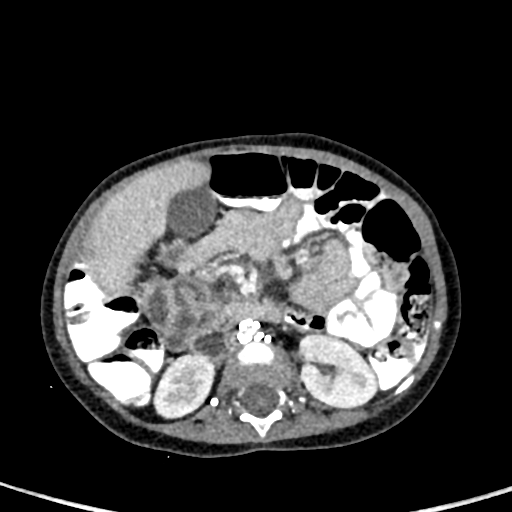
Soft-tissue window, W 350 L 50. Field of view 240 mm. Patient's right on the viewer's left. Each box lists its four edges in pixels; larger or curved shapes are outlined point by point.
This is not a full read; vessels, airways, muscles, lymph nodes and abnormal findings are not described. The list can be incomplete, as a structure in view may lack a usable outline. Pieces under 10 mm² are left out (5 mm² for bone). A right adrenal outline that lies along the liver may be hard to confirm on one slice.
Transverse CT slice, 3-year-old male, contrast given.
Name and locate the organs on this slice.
Large intestine: outline (76, 259) (86, 264) (106, 293) (135, 294) (144, 319) (163, 339) (164, 361) (146, 405) (128, 407) (120, 404) (92, 378) (72, 348) (64, 326) (63, 289) (68, 269); outline (250, 150) (308, 157) (360, 174) (390, 193) (414, 222) (431, 267) (432, 318) (422, 359) (393, 387) (385, 391) (379, 389) (378, 376) (367, 357) (369, 350) (393, 331) (398, 313) (396, 294) (382, 285) (378, 270) (362, 248) (361, 225) (371, 202) (343, 201) (337, 209) (320, 217) (316, 216) (310, 202) (293, 196) (268, 212) (228, 207) (207, 185) (208, 156). Liver at outline (185, 161) (203, 163) (206, 167) (205, 181) (180, 187) (166, 198) (162, 210) (163, 231) (147, 245) (134, 282) (123, 291) (107, 291) (96, 278) (82, 250) (93, 221) (110, 198) (126, 185). The small intestine is at outline (177, 275) (201, 280) (210, 291) (210, 299) (195, 331) (189, 338) (188, 348) (171, 352) (163, 335) (145, 316) (141, 294) (144, 286) (153, 276) (169, 280); outline (290, 198) (308, 203) (317, 219) (337, 211) (343, 203) (368, 203) (359, 225) (361, 251) (376, 270) (380, 286) (394, 294) (396, 302) (391, 331) (372, 345) (358, 348) (329, 333) (300, 332) (284, 319) (287, 297) (299, 271) (334, 235) (332, 230) (318, 233) (266, 262) (238, 251) (220, 253) (193, 270) (169, 269) (157, 261) (162, 249) (174, 238) (181, 237) (188, 244) (194, 244) (208, 236) (228, 210) (268, 214). The right kidney is at outline (187, 354) (205, 355) (212, 360) (214, 378) (210, 390) (202, 403) (193, 411) (174, 418) (161, 417) (157, 414) (153, 401) (157, 385) (166, 368) (173, 361). Gallbladder at outline (185, 187) (199, 187) (206, 190) (211, 194) (215, 203) (213, 219) (208, 227) (199, 233) (186, 237) (172, 231) (164, 222) (164, 207) (168, 198) (177, 190). The duodenum is at outline (237, 302) (272, 304) (281, 310) (282, 319) (280, 322) (273, 322) (246, 317) (238, 321) (230, 334) (229, 351) (217, 363) (214, 362) (210, 355) (194, 351) (190, 346) (192, 337) (218, 311). The pancreas is at left=210, top=300, right=223, bottom=311. Spinal canal: outline (258, 383) (266, 383) (271, 385) (277, 394) (277, 402) (274, 408) (272, 411) (265, 415) (257, 415) (251, 413) (243, 405) (243, 396) (246, 390) (250, 386). Left kidney at outline (309, 334) (337, 338) (348, 344) (366, 362) (377, 380) (377, 389) (367, 402) (356, 407) (339, 408) (323, 403) (311, 394) (301, 378) (303, 362) (299, 355) (299, 343). Bones at outline (256, 342) (266, 345) (273, 354) (272, 358) (268, 363) (243, 363) (238, 357) (239, 353); outline (275, 410) (279, 410) (281, 412) (281, 417) (279, 419) (274, 420) (270, 424) (263, 436) (249, 421) (243, 421) (240, 419) (240, 416) (243, 413) (248, 413) (257, 418) (265, 418); left=396, top=376, right=413, bottom=393. The skin surface is at outline (280, 133) (314, 134) (359, 150) (398, 174) (425, 201) (448, 241) (459, 278) (460, 322) (451, 354) (431, 390) (410, 414) (389, 429) (349, 445) (204, 459) (130, 443) (108, 430) (82, 406) (60, 379) (46, 350) (40, 304) (44, 278) (54, 250) (85, 198) (122, 166) (181, 144).